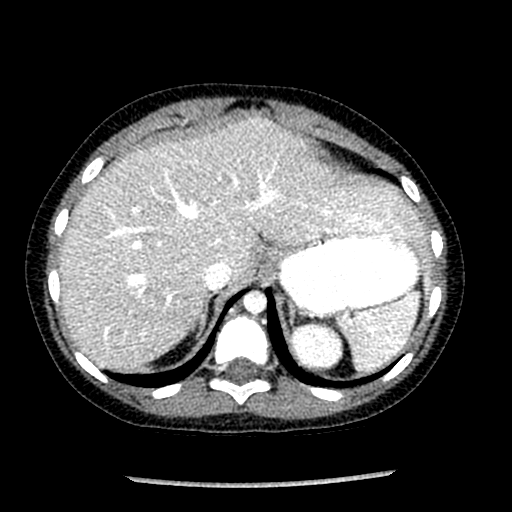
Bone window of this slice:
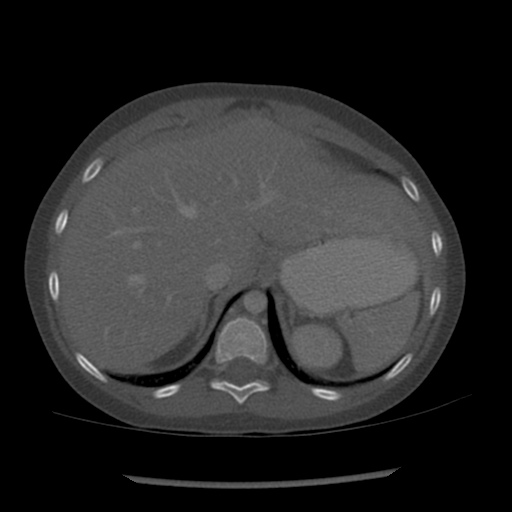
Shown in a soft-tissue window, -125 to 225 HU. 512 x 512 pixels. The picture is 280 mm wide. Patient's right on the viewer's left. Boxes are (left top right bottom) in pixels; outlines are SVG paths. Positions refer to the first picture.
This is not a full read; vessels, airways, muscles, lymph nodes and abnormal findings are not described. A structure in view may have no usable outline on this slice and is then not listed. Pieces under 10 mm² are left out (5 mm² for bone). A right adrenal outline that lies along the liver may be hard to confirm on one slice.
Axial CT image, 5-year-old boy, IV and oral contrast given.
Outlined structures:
Vertebral canal at outline M237 359H246L255 365L256 373L253 379L244 383H235L226 376V369L228 365L232 361Z. Right lung: outline M208 341H210L211 344L209 350L203 358L185 376L176 381L166 383L163 385L146 386L137 385L123 379L128 378L130 376L160 374L163 372L175 370L189 362L204 347Z. The left lung is at outline M270 298L273 301L275 314L279 324L283 342L285 344V348L297 369L301 370L314 380L311 383H307L299 379L282 362L274 348V345L270 337V332L268 330V302Z. The esophagus is at outline M264 254L272 255L276 262L273 271L269 274L260 273L256 268L257 259Z. Liver at outline M234 127L268 128L301 140L349 183L385 205L398 219L405 236L402 239L376 230H364L331 233L294 245L264 242L247 268L237 275L226 262L212 263L204 275L206 296L203 306L179 341L158 357L139 365L118 367L102 362L74 335L62 299V245L74 211L90 188L129 154L149 146Z. The spleen is at outline M416 291L420 293L419 308L413 329L406 342L381 365L367 371L357 370L352 360L349 342L336 323V318L350 312L380 308Z. Stomach at outline M352 234L384 236L405 244L419 268V276L413 286L402 296L380 305L326 316L311 313L290 299L278 280L281 259L319 240Z. The right adrenal is at (191 308 208 336). Left adrenal: (287 300 304 324). Left kidney: outline M310 323L329 326L338 334L341 340V355L338 361L331 367H309L301 362L294 352L292 347V333L294 328Z. Bone: (48 271 60 300); (54 209 68 234); (76 353 107 381); (82 158 102 182); (154 384 179 398); outline M213 381H226L237 386H242L251 381H260L262 383L265 382L269 388L264 391H255L251 393L243 402L239 403L228 392L213 388L210 385V383Z; outline M237 317L255 322L264 333L267 346L265 349V361L262 364L241 355L221 363L216 361L215 353L218 336L223 327L230 320Z; (312 388 340 400); (384 354 411 379); (402 177 419 201); (429 287 441 315); (431 231 442 256). Body surface (skin): outline M212 82L289 86L341 102L382 128L412 156L447 209L463 256L464 285L459 314L447 343L424 379L387 410L342 426L282 434L220 436L141 428L110 416L86 400L69 384L52 360L32 313L25 277L30 229L48 189L85 138L122 106L159 90Z.